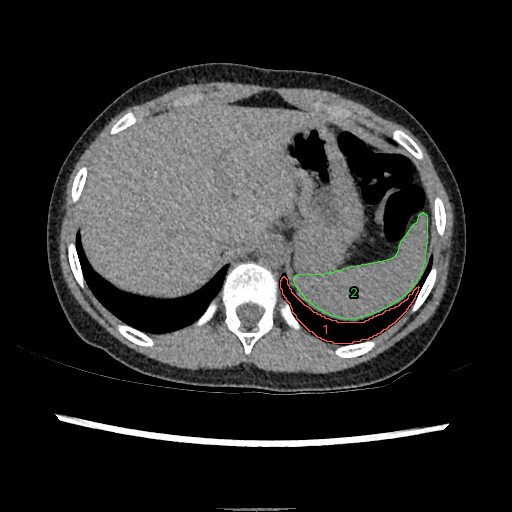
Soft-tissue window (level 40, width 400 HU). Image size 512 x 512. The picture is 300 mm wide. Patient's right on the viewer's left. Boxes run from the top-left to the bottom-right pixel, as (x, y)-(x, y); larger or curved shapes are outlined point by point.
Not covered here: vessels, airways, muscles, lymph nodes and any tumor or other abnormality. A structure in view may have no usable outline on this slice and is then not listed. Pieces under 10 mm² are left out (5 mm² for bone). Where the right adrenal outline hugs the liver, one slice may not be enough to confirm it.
Pediatric CT, axial slice, female, 9 years old.
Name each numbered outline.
1: left lung
2: spleen
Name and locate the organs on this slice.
- Right lung: outline (79, 245) (91, 269) (114, 288) (134, 296) (154, 300) (185, 298) (204, 287) (222, 269) (225, 270) (225, 274) (219, 290) (194, 321) (172, 331) (152, 333) (123, 321) (100, 302) (86, 282) (78, 256)
- Liver: outline (206, 105) (293, 110) (318, 116) (325, 123) (300, 125) (292, 129) (281, 143) (281, 157) (295, 184) (295, 200) (289, 211) (275, 218) (255, 237) (225, 248) (208, 277) (190, 291) (158, 296) (126, 289) (97, 270) (83, 244) (81, 206) (90, 173) (103, 150) (132, 126) (163, 113)
- Spinal canal: (237, 303)-(262, 324)
- Left lung: outline (283, 276) (287, 279) (291, 291) (305, 305) (314, 312) (338, 322) (363, 322) (397, 306) (416, 287) (419, 287) (415, 298) (406, 311) (380, 333) (368, 339) (352, 343) (333, 343) (317, 337) (296, 318) (280, 288) (280, 280)
- Stomach: outline (307, 125) (321, 126) (329, 132) (362, 213) (360, 234) (348, 246) (339, 264) (324, 272) (302, 271) (294, 262) (293, 237) (302, 221) (299, 208) (301, 188) (282, 155) (282, 146) (292, 131)
- Pancreas: (286, 212)-(300, 228)
- Spleen: outline (422, 212) (427, 215) (423, 267) (410, 290) (391, 305) (362, 317) (337, 317) (314, 306) (295, 286) (293, 277) (297, 274) (329, 273) (393, 257) (400, 241)
- Large intestine: outline (343, 129) (353, 132) (375, 150) (400, 152) (411, 160) (415, 180) (423, 188) (426, 202) (410, 219) (401, 238) (395, 242) (384, 237) (381, 226) (375, 220) (376, 209) (366, 206) (362, 200) (358, 180) (350, 171) (337, 144) (337, 134)
- Bones: outline (70, 245) (73, 245) (79, 261) (82, 285) (77, 281) (70, 266) (68, 257) (68, 249); (72, 168)-(86, 200); (112, 113)-(135, 133); outline (121, 326) (127, 326) (141, 332) (152, 341) (152, 344) (148, 346) (143, 346) (130, 341) (120, 332) (119, 328); (199, 306)-(214, 324); outline (243, 264) (254, 264) (267, 270) (275, 284) (272, 325) (254, 342) (248, 353) (246, 353) (241, 340) (226, 323) (227, 316) (224, 300) (224, 289) (228, 276) (234, 269) with a hole (248, 300) (255, 301) (266, 309) (258, 324) (259, 330) (255, 333) (244, 333) (237, 329) (240, 322) (235, 314) (235, 308) (238, 304); (282, 305)-(298, 328); (336, 342)-(373, 357); outline (398, 130) (404, 133) (417, 145) (421, 152) (420, 158) (413, 155) (394, 138) (394, 133); outline (433, 269) (436, 273) (434, 283) (422, 303) (416, 309) (414, 309) (413, 307) (416, 303) (418, 295) (426, 279); (434, 199)-(446, 234)
- Skin surface: outline (216, 62) (319, 72) (370, 88) (405, 109) (423, 127) (445, 159) (463, 206) (463, 270) (453, 303) (441, 327) (419, 357) (401, 372) (366, 387) (328, 393) (284, 394) (259, 389) (184, 385) (154, 379) (130, 369) (84, 340) (70, 324) (54, 289) (46, 245) (50, 199) (65, 159) (90, 124) (136, 84) (178, 68)